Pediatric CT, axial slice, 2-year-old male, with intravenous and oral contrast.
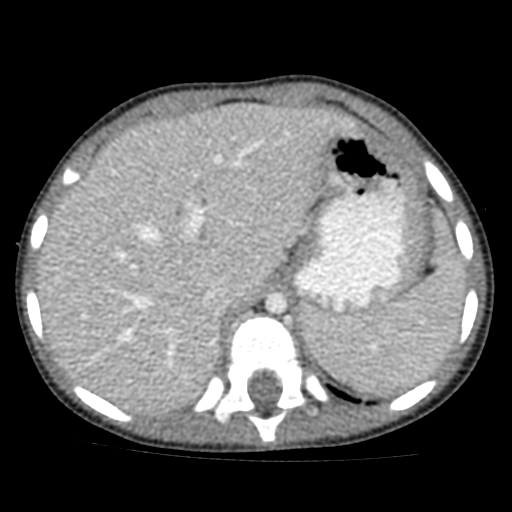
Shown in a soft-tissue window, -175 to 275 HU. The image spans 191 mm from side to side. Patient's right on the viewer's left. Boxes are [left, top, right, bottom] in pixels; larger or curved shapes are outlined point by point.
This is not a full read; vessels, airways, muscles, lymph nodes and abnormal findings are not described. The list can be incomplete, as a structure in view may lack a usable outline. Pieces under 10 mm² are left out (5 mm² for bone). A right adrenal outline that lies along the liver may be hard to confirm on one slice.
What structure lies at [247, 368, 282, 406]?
Spinal canal.
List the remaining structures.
Liver: outline 234,103 337,112 351,118 357,129 337,132 330,140 315,178 303,225 268,279 251,300 229,307 224,312 217,360 198,397 169,415 136,415 77,382 56,359 48,341 37,293 42,242 57,202 117,135 150,120; 86.3 cm²
Stomach: outline 345,132 367,134 394,151 412,168 423,189 428,225 425,256 414,282 376,307 352,312 312,303 299,295 286,280 322,164 335,135; 26.0 cm²
Spleen: outline 432,204 441,209 447,220 467,276 455,339 440,365 426,378 406,389 388,394 368,394 351,389 325,371 308,349 298,324 299,299 332,312 360,314 380,308 404,294 434,271 429,262 434,248; 20.2 cm²
Bones: [26, 292, 42, 337]; [31, 215, 47, 248]; [63, 169, 79, 183]; outline 77,386 95,394 115,406 124,414 129,416 130,419 127,421 121,421 111,418 94,409 85,403 77,395 74,390; outline 255,317 271,318 286,329 293,342 294,359 301,369 299,391 304,401 284,411 275,427 274,438 269,441 262,439 249,417 267,420 284,411 277,404 283,387 273,369 256,369 247,379 247,394 253,404 251,409 232,411 223,421 216,417 219,400 211,408 202,411 195,409 214,377 219,378 223,385 221,399 230,391 228,372 232,363 234,334 241,324; [306, 375, 326, 400]; [390, 381, 435, 410]; [425, 162, 452, 201]; [456, 221, 472, 259]; [460, 290, 477, 341]
Skin surface: outline 289,74 331,78 381,98 421,131 460,180 483,226 493,268 491,320 476,364 459,388 428,414 395,431 352,445 274,453 199,453 145,446 103,431 70,410 50,390 34,364 20,326 15,298 16,258 26,218 38,193 65,152 89,126 120,103 142,92 185,82 238,81